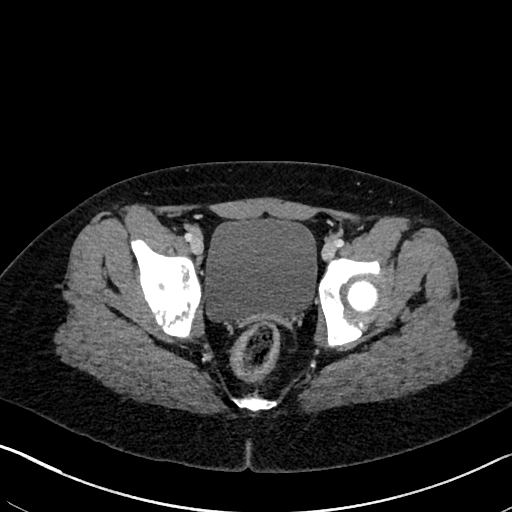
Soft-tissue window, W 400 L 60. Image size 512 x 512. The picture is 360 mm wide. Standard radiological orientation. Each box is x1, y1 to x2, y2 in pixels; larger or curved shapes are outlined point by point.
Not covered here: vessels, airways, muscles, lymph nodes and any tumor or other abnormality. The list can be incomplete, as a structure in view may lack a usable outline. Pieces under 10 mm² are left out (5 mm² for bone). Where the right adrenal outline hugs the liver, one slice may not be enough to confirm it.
CT, axial slice, 9-year-old female, with contrast.
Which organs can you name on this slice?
Urinary bladder, rectum and left femoral head.
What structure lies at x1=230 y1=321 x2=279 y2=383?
Rectum.
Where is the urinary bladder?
Outline [252, 219, 296, 222, 310, 231, 316, 250, 313, 297, 302, 311, 285, 315, 260, 313, 212, 320, 205, 307, 212, 236, 225, 222]; 49.6 cm².
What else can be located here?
Left femoral head: x1=348 y1=281 x2=378 y2=311; 3.7 cm²
Other bones: outline [136, 240, 143, 241, 152, 251, 160, 255, 185, 257, 192, 263, 200, 297, 187, 335, 177, 336, 166, 333, 163, 325, 157, 322, 140, 283, 138, 261, 131, 244]; x1=235 y1=398 x2=275 y2=410; outline [341, 258, 360, 262, 376, 261, 379, 265, 379, 271, 376, 274, 369, 272, 352, 275, 339, 287, 338, 293, 339, 300, 343, 306, 343, 317, 350, 325, 360, 330, 361, 334, 356, 339, 346, 343, 330, 345, 328, 343, 326, 320, 320, 301, 319, 287, 330, 263, 333, 260]
Skin surface: outline [232, 160, 329, 164, 393, 180, 431, 199, 508, 260, 511, 264, 511, 408, 444, 441, 383, 461, 319, 473, 264, 475, 253, 471, 204, 471, 176, 463, 139, 459, 70, 433, 1, 401, 1, 270, 47, 227, 112, 184, 173, 166]